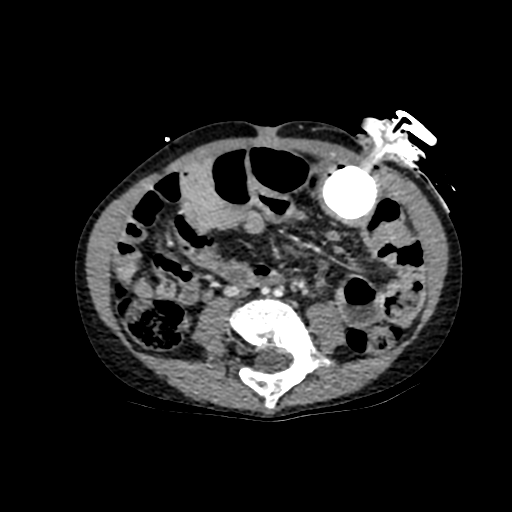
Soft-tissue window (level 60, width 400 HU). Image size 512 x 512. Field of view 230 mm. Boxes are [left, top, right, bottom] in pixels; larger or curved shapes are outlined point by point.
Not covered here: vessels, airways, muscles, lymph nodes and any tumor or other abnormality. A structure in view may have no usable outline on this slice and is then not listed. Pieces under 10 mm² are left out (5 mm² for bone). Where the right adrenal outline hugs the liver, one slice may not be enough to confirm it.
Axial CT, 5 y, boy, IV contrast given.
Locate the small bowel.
Outline 245,146 274,147 294,152 311,163 348,162 376,171 381,186 399,204 405,223 423,250 426,295 421,309 409,324 400,325 386,319 362,326 344,322 335,299 336,287 343,276 360,275 382,290 386,281 397,275 375,258 357,229 326,213 303,189 294,194 293,201 305,219 292,218 275,223 267,219 258,233 246,231 239,224 209,231 226,260 261,262 280,274 285,279 284,283 245,288 192,262 174,233 177,202 162,209 147,230 147,237 136,246 141,254 141,266 132,278 143,278 156,287 159,281 150,259 155,251 163,250 199,275 197,302 186,304 171,297 141,296 121,281 114,271 113,255 132,205 166,173; [316, 258, 329, 294].
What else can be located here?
Large bowel: outline 115,280 118,280 136,296 166,298 180,303 185,311 181,324 183,334 181,343 169,350 152,350 138,343 129,333 116,311 113,294; [345, 325, 402, 355]
Bone: outline 261,300 272,300 290,307 307,330 315,350 329,361 328,364 322,362 308,372 301,381 281,394 270,408 266,406 266,398 242,380 239,371 245,367 255,372 274,374 289,368 294,357 276,345 258,346 249,342 230,323 230,318 238,309
Body surface (skin): outline 297,121 324,123 345,131 365,149 398,164 412,166 427,177 441,195 461,254 459,302 442,344 417,372 387,390 348,403 278,419 255,419 183,405 147,395 129,386 104,364 95,351 78,306 76,253 88,219 124,178 183,134 219,122 270,126